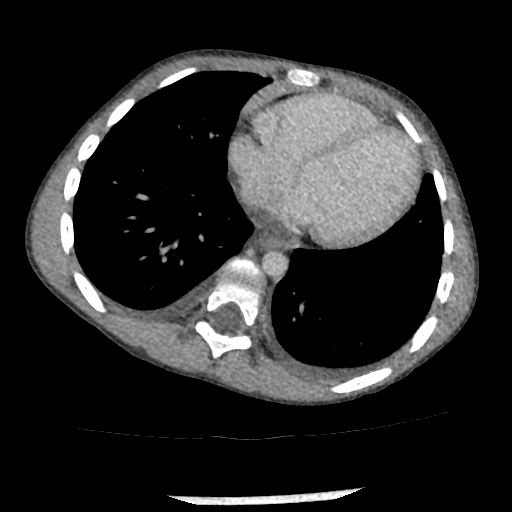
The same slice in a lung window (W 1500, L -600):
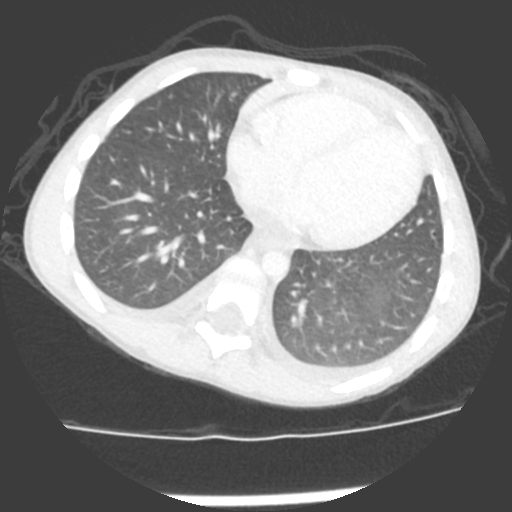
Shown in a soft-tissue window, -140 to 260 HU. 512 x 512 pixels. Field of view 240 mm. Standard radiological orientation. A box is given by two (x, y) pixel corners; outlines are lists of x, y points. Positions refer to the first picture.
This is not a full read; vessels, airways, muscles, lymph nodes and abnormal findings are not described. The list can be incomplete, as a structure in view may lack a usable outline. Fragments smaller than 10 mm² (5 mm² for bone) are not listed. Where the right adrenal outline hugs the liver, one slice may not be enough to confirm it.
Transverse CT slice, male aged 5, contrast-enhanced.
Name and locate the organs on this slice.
The spinal canal is at (213, 304)-(242, 333). Heart at outline (310, 91) (342, 96) (374, 111) (410, 139) (420, 158) (421, 179) (406, 210) (381, 232) (354, 245) (325, 247) (264, 227) (245, 209) (232, 181) (230, 147) (243, 122) (277, 98). Thymus at outline (275, 83) (294, 84) (305, 88) (305, 90) (289, 92) (279, 95) (264, 103) (244, 118) (240, 119) (240, 114) (246, 103) (256, 93). Esophagus: (260, 236)-(285, 248). The left lung is at outline (426, 175) (432, 176) (439, 201) (443, 252) (435, 292) (421, 322) (396, 349) (370, 363) (332, 367) (297, 359) (282, 346) (272, 323) (272, 297) (277, 284) (288, 272) (292, 253) (298, 248) (357, 248) (381, 236) (416, 203). Bones: (60, 213)-(73, 252); (64, 168)-(80, 199); outline (75, 273) (82, 275) (94, 289) (104, 309) (103, 311) (97, 310) (85, 298) (76, 283) (74, 277); (78, 134)-(99, 160); (107, 99)-(133, 125); (160, 68)-(194, 86); outline (199, 322) (205, 322) (217, 334) (222, 336) (227, 336) (230, 338) (246, 336) (250, 341) (250, 345) (242, 349) (229, 349) (214, 357) (210, 345) (195, 328); outline (225, 284) (232, 284) (238, 287) (245, 288) (257, 295) (257, 313) (253, 319) (253, 322) (250, 325) (246, 323) (244, 315) (239, 305) (235, 301) (229, 300) (220, 304) (212, 310) (209, 310) (207, 308) (209, 297) (213, 292) (218, 290) (219, 286); (231, 260)-(257, 274); (289, 70)-(317, 85); outline (383, 368) (389, 368) (391, 371) (384, 378) (375, 383) (348, 392) (337, 392) (332, 389) (356, 377); outline (398, 113) (404, 116) (412, 125) (421, 141) (414, 141) (398, 118); (410, 317)-(436, 351); (434, 170)-(446, 200); (437, 272)-(454, 302); (444, 221)-(454, 253). Skin surface: outline (214, 49) (280, 57) (370, 76) (410, 98) (436, 130) (459, 182) (473, 227) (478, 260) (477, 293) (471, 312) (459, 331) (433, 356) (387, 387) (340, 403) (303, 406) (249, 397) (180, 375) (144, 361) (117, 345) (57, 298) (34, 271) (26, 250) (28, 213) (44, 176) (69, 140) (101, 106) (145, 69) (177, 54).